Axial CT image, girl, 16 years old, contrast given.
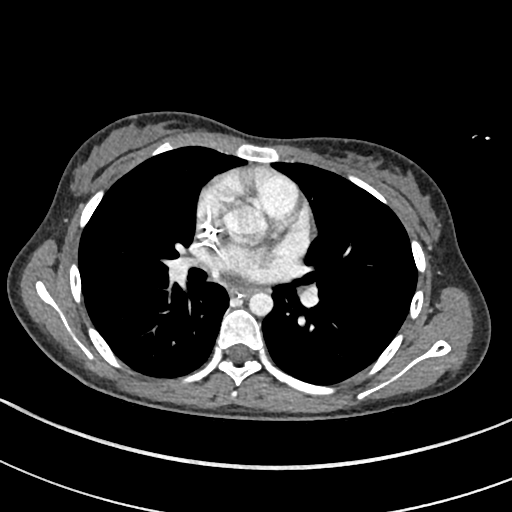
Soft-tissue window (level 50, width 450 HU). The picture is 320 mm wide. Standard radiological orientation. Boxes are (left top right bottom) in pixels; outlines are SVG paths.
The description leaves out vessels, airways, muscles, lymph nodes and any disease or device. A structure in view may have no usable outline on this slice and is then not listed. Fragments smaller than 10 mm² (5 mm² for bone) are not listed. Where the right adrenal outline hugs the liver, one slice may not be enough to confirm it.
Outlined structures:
Right breast: outline M160 119H187L192 120L194 124L185 131L164 135L152 143L122 153L95 173L82 197H77L69 191L70 174L90 149L104 136L129 124Z
Right lung: outline M188 146L209 148L239 158L242 163L216 173L201 186L195 203V229L191 242L186 246L176 241L173 248L177 256L159 259L167 267V286L162 289L167 292L169 304L172 288L175 284L180 287L187 296V312L191 316L188 272L197 268L205 273L206 282L218 284L227 293L228 301L207 358L183 375L158 377L137 371L122 360L97 329L84 301L78 251L86 225L115 183L150 158Z
Heart: outline M244 166L270 167L290 179L302 193L311 212L314 236L298 268L286 281L267 285L231 282L210 273L190 256L201 191L216 176Z
Spinal canal: (228 344 249 363)
Esophagus: (229 286 252 305)
Left lung: outline M280 162L307 164L332 172L384 204L407 234L417 271L407 314L391 340L368 365L335 383H311L279 367L268 350L262 330V322L274 307V289L280 284H290L316 268L306 264L308 249L318 235L312 207L300 186L274 166Z with a hole M350 244L352 249L343 258L341 255Z with a hole M313 281L318 286L320 301L313 308H304L299 303L295 286Z with a hole M300 314L306 318V325L302 328L297 324Z
Left breast: outline M337 147L372 150L395 160L415 173L430 189L439 205L444 223L442 241L438 244L434 242L414 207L395 188L365 171L326 155L328 150Z
Bones: outline M38 281H40L44 285L47 292L55 302L65 318L67 325L71 329L76 338L92 355L90 359L68 332L60 316V313L53 306L45 302L39 296L36 290V282Z; (69 265 80 301); outline M98 192L102 193L101 198L88 220L82 226L80 224L82 211L87 203Z; outline M91 328L95 330L106 343L115 358L119 366L118 367L109 363L96 349L89 334V330Z; (153 142 171 154); outline M235 310L248 314L255 320L258 325L263 354L274 368L301 382L330 388L332 391L326 394H313L281 381L266 368L258 349H252L241 342L223 348L220 351V358L217 363L231 362L236 368H242L247 361H255L260 365L259 369L247 375L238 385L217 364L201 378L185 381V379L200 372L210 363L216 348L219 346L218 340L224 318L227 313L229 314Z; (237 145 277 162); outline M351 176L371 186L385 199V202L352 181L350 179Z; outline M441 339L450 346V350L446 354L442 356H432L424 358L415 363L401 375L385 385L361 398L358 397V395L362 392L389 381L413 360L424 354L438 340Z; outline M399 335L402 338L399 347L395 353L381 368L373 373H370L382 353L391 342Z; (410 291 423 318); (412 241 425 271)
Skin surface: outline M166 110L197 114L266 138L329 136L364 140L394 150L414 162L443 195L459 249L487 306L491 333L485 354L475 370L446 393L369 417L325 423H263L239 418L201 419L138 407L93 391L57 365L28 334L10 304L6 284L12 263L46 215L70 159L91 136L121 118Z